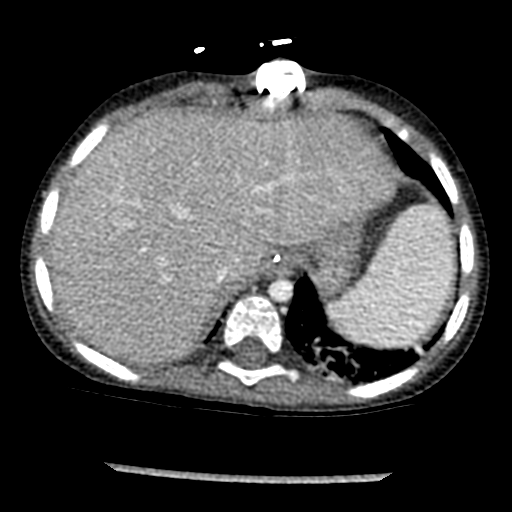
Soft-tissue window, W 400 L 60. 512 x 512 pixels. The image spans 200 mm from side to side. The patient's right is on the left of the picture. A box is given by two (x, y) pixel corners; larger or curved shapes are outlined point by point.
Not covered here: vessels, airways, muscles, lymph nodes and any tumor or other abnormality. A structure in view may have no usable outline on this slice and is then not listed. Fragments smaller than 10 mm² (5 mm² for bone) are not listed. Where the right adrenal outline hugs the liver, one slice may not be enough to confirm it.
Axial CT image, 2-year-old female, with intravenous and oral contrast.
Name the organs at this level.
Liver, vertebral canal, esophagus, left lung, stomach and spleen.
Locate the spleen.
Outline (424, 203) (437, 206) (445, 214) (452, 238) (451, 284) (439, 314) (419, 338) (404, 347) (373, 347) (349, 339) (331, 323) (326, 307) (364, 274) (397, 216) (411, 205).
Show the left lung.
At (286, 279)-(325, 347); outline (362, 350) (372, 350) (380, 353) (402, 352) (405, 354) (411, 352) (415, 356) (415, 358) (408, 364) (396, 369) (394, 369) (394, 366) (390, 362) (381, 372) (375, 368) (367, 377) (362, 378) (360, 376) (363, 371) (362, 362) (358, 359) (358, 355); outline (387, 130) (408, 146) (432, 170) (447, 197) (448, 206) (446, 206) (421, 179) (410, 175) (400, 166) (386, 138) (385, 131).
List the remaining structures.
Liver: outline (166, 107) (254, 115) (320, 110) (340, 113) (354, 121) (374, 145) (389, 171) (391, 189) (380, 205) (346, 225) (325, 249) (304, 244) (281, 244) (269, 249) (254, 275) (222, 289) (189, 351) (165, 363) (137, 365) (100, 350) (69, 321) (52, 286) (49, 242) (62, 196) (87, 157) (128, 120) (149, 110)
Vertebral canal: (233, 338)-(268, 367)
Esophagus: (265, 252)-(288, 272)
Stomach: (314, 223)-(361, 301)
Bone: (35, 259)-(52, 309); (41, 191)-(58, 232); (71, 125)-(106, 164); outline (76, 344) (81, 344) (109, 358) (124, 367) (137, 378) (135, 380) (126, 380) (106, 371) (87, 359) (78, 350); outline (223, 362) (229, 363) (243, 370) (258, 370) (269, 368) (272, 366) (279, 366) (287, 372) (293, 371) (297, 376) (293, 380) (286, 373) (276, 373) (272, 375) (266, 375) (254, 383) (246, 384) (238, 376) (221, 369) (219, 365); (225, 296)-(281, 351); outline (407, 370) (414, 370) (410, 378) (387, 391) (371, 397) (356, 396) (350, 393) (350, 391) (353, 389) (383, 380); (431, 155)-(457, 202); (445, 295)-(468, 340); (460, 225)-(473, 272)
Body surface (skin): outline (272, 60) (289, 60) (316, 70) (349, 74) (382, 84) (414, 104) (445, 137) (477, 199) (489, 248) (487, 299) (471, 344) (444, 377) (418, 395) (375, 409) (331, 415) (284, 413) (142, 393) (104, 385) (77, 373) (53, 355) (38, 336) (26, 309) (20, 281) (22, 234) (30, 205) (48, 166) (68, 137) (99, 104) (135, 82) (182, 70) (242, 72)